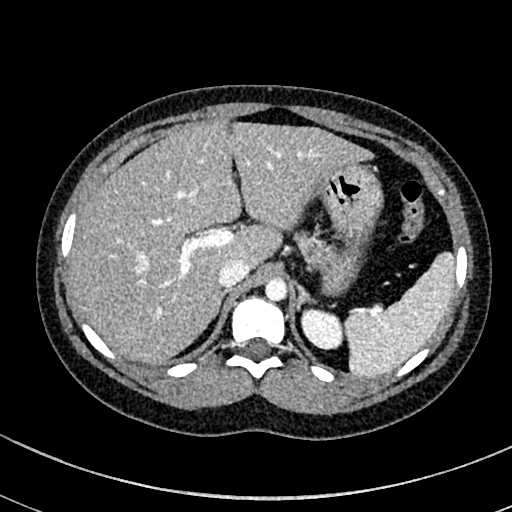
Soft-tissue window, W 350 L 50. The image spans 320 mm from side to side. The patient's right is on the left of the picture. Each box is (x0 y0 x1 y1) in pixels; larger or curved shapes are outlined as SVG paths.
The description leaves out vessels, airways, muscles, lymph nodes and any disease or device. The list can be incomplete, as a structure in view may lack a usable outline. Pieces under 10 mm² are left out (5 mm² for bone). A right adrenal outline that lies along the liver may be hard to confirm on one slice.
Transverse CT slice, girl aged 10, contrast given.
Anatomy:
[{"structure": "vertebral canal", "location": ["outline M253 337H263L269 342L270 352L266 358L261 360H251L245 357L243 353L244 342L247 339Z"]},
{"structure": "liver", "location": ["outline M219 120L316 126L370 151L376 157L344 162L327 172L312 190L292 230L281 232V245L242 280L220 290L209 322L183 350L164 360L129 357L110 346L90 325L72 294L68 268L78 220L99 186L125 163L174 132Z"]},
{"structure": "spleen", "location": ["outline M445 250L455 258V280L448 305L434 331L399 365L376 375H352L348 368L349 343L344 319L355 313H378L386 309L418 279L436 255Z"]},
{"structure": "stomach", "location": ["outline M350 163L363 164L377 176L383 189L384 208L362 269L348 293L343 298H335L323 295L320 287L324 276L340 257L342 242L317 189L333 170Z"]},
{"structure": "pancreas", "location": ["outline M300 227H307L312 229L340 249L337 259L326 271L322 273L317 271L311 267L302 256L293 239L294 231Z"]},
{"structure": "large bowel", "location": ["outline M410 178L418 179L423 186L424 225L421 232L414 241L407 244H401L397 240V237L401 232V224L403 221L401 211L400 185L404 180Z"]},
{"structure": "right adrenal", "location": ["outline M228 287L230 288L223 297L217 314L213 318L219 297L222 291Z"]},
{"structure": "left adrenal", "location": ["outline M294 280L298 281L318 304L311 305L303 303L300 306L301 310L298 312L296 309L297 288L293 283Z"]},
{"structure": "left kidney", "location": ["outline M309 307L328 310L337 315L343 330V343L338 348L333 350L319 349L312 345L305 337L300 324V316L303 310Z"]},
{"structure": "bone", "location": ["outline M72 215L75 216L74 231L69 250L64 255L62 251V235L64 232L65 225Z", "outline M84 325L88 326L94 331L112 353L113 357L105 355L90 342L84 332Z", "outline M184 363L195 364V367L189 373L183 376H173L168 373V370L174 366Z", "outline M235 355L249 359L256 364L269 358L276 357L281 362V365L275 367H268L259 377H256L243 366L229 365L227 363V361Z", "outline M254 298L275 306L281 312L283 318V335L277 343L269 342L261 336L250 337L239 342L236 341L232 325L234 311L240 303Z", "(312 366 333 381)", "outline M426 349L427 353L425 357L416 366L401 375L397 374L408 360L419 352Z", "outline M460 248H463L466 255V272L463 283L461 285L458 283L456 278L455 269L457 263V254Z"]},
{"structure": "body surface (skin)", "location": ["outline M229 84L317 88L387 106L427 131L457 163L473 187L485 217L491 250V292L485 324L458 375L437 398L413 415L369 433L324 441L259 431L213 437L186 435L142 423L108 407L73 377L55 352L38 305L36 250L48 202L61 176L87 144L135 108L175 92Z"]}]